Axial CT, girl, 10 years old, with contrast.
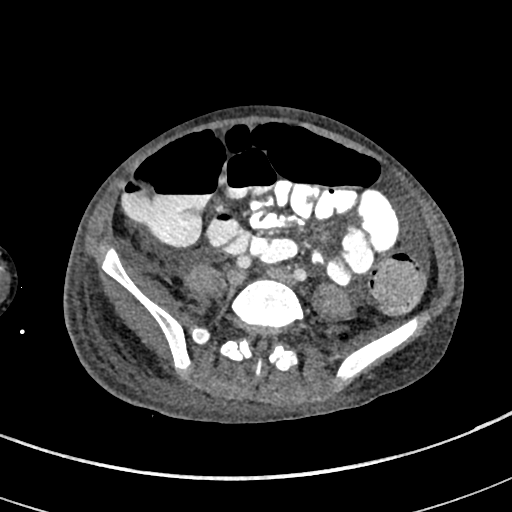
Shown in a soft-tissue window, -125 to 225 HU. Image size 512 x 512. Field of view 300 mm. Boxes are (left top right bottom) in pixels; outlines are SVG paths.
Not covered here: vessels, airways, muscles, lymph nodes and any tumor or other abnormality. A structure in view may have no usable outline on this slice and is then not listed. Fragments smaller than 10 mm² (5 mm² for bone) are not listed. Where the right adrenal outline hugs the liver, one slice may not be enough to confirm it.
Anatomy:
| Label | Position |
|---|---|
| Large intestine | outline M261 122H284L289 125V130L305 126L326 138L373 156L381 165V173L373 185L364 189L295 183L275 171L266 148L252 145L232 153L226 146L227 158L219 173L217 191L204 205L203 226L196 243L170 245L125 216L119 201L122 189L138 164L151 153L176 138L205 128L214 129L225 144V133L233 125L244 123L253 127Z; outline M396 250L410 253L422 266L427 281L423 295L415 308L402 315L392 316L382 312L375 304L368 292L366 280L373 262L380 256Z |
| Small intestine | outline M252 147L261 150L273 171L292 184L380 190L397 215V240L373 259L363 275H353L346 287L330 281L324 275V268L312 263L311 252L316 247L331 257L340 251L348 226L359 227L362 224L354 208L329 219H310L298 227L255 228L253 231L259 237L291 238L296 242L297 255L283 262L266 263L250 253L232 255L215 248L204 236L205 207L218 192L220 174L228 159Z; (320 231 331 241) |
| Bones | outline M111 249L115 252L121 266L133 284L150 301L170 315L180 325L185 341V350L189 360V363L184 368L176 366L168 340L161 326L150 311L126 287L103 269L102 266L104 260Z; (193 329 208 343); outline M244 340L247 343L250 352V355L248 357H246L243 354L241 359L239 360L232 359L221 351L223 345L229 341H233L239 344Z; outline M266 280L282 284L292 291L301 309V318H295L284 325L276 327L248 323L236 313L232 305L240 293L250 284Z; (257 363 259 373); outline M277 346H281L285 351H290L295 357L296 362L292 363L286 369H280L269 358Z; outline M414 319L416 321L415 329L403 341L377 357L351 376L344 378L338 375V371L343 362L354 352Z |
| Skin surface | (1 249 17 311); outline M244 105L296 108L326 116L352 128L399 162L427 191L447 219L463 263L461 306L443 355L413 383L360 407L305 419L268 424L200 423L166 417L126 403L103 388L80 362L64 320L63 290L76 231L91 199L118 167L164 134L210 112Z |